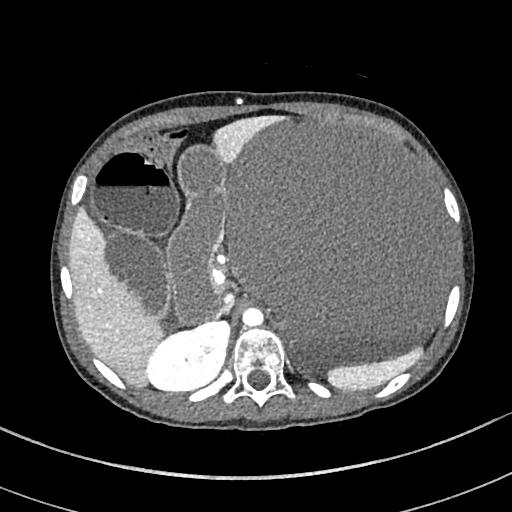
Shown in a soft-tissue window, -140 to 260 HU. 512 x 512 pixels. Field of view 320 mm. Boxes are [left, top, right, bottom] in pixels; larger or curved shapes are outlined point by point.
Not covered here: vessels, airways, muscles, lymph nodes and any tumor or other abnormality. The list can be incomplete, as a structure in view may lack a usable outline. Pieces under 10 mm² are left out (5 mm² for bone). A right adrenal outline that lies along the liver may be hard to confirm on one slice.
Axial CT, girl, 9 years old, contrast given.
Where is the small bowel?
Outline 125,152 136,153 164,169 179,199 177,221 168,232 155,239 165,262 172,300 170,312 160,319 150,315 138,297 109,268 106,237 91,200 91,186 97,171 107,160.
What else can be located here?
Vertebral canal: [247, 369, 268, 389]
Liver: outline 80,208 103,235 103,257 108,271 137,299 162,331 162,337 145,365 147,384 142,387 128,384 106,364 90,347 78,324 69,247; outline 258,116 286,117 262,127 245,143 233,161 225,162 214,143 214,133 218,129 238,120
Spleen: outline 421,346 423,348 422,353 413,364 393,378 379,385 360,390 340,390 334,387 327,378 328,372 332,369 390,360
Stomach: outline 318,120 371,128 397,140 411,151 439,186 444,206 459,233 461,260 439,319 421,342 382,360 311,369 297,361 286,329 276,313 240,281 228,254 227,232 230,171 247,145 273,125
Duodenum: outline 197,144 210,146 219,156 225,172 224,226 210,261 211,279 221,302 211,318 186,325 180,321 175,308 167,245 188,203 178,177 178,161 188,147
Large bowel: outline 180,128 188,128 190,131 177,147 173,162 169,169 163,167 137,151 125,150 118,153 113,153 112,151 117,144 124,140 145,134
Right adrenal: [216, 299, 233, 320]
Right kidney: outline 223,320 230,328 225,356 221,369 210,383 185,391 168,391 150,382 147,365 161,342 172,334
Bone: [60, 267, 72, 297]; [72, 176, 86, 204]; outline 95,359 99,360 108,367 118,377 124,386 122,388 118,387 106,378 96,367 94,363; outline 226,370 231,374 232,378 214,394 202,400 190,400 189,398 193,393 215,384 220,378 220,376; outline 255,328 271,332 280,341 284,354 284,365 281,372 294,396 289,397 285,393 275,393 261,405 249,395 239,395 230,402 226,402 224,396 236,383 237,376 234,369 236,343 244,332 with a hole 254,368 263,368 271,376 270,383 259,391 250,386 246,380 248,372; [309, 383, 329, 397]; outline 402,374 409,375 402,386 385,396 377,396 377,394 381,392 395,377; outline 446,189 451,193 457,205 459,213 459,218 457,221 451,216 445,205 444,191; outline 456,286 459,292 458,304 451,321 446,325 445,314 448,298 452,290
Body surface (skin): outline 212,90 316,91 367,98 402,114 431,143 453,176 469,214 474,273 461,339 447,364 423,390 398,404 348,421 250,434 179,429 140,419 110,402 75,370 58,335 50,287 52,238 66,183 93,142 124,114 157,100